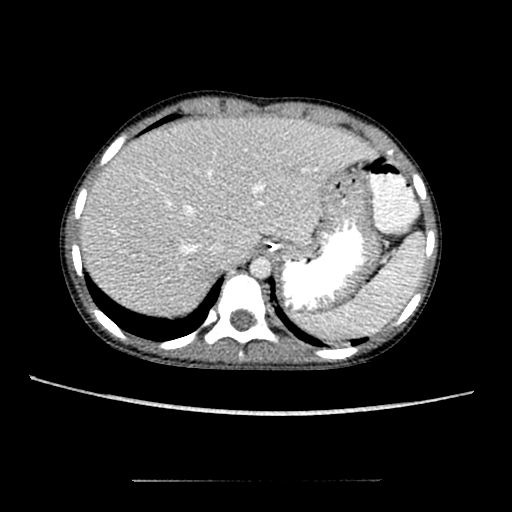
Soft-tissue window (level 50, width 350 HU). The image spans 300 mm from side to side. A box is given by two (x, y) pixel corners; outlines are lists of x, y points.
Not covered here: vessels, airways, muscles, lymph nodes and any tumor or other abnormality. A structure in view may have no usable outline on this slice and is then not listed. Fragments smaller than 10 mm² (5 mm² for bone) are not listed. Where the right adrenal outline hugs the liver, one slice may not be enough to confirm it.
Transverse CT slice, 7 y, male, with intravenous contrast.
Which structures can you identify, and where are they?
| Structure | Location |
|---|---|
| Liver | outline (236, 117) (310, 121) (358, 138) (377, 155) (350, 163) (326, 180) (317, 223) (305, 243) (296, 243) (277, 234) (263, 235) (235, 266) (221, 269) (213, 276) (188, 312) (153, 315) (121, 303) (96, 283) (84, 260) (82, 219) (94, 183) (119, 152) (147, 134) (193, 120) |
| Right lung | outline (88, 280) (112, 301) (126, 310) (163, 321) (174, 321) (187, 317) (199, 307) (213, 286) (217, 282) (220, 284) (215, 301) (207, 311) (205, 318) (195, 329) (179, 337) (157, 340) (136, 335) (113, 321) (96, 304) (88, 288) |
| Spinal canal | (230, 309)-(256, 330) |
| Esophagus | (261, 237)-(282, 253) |
| Stomach | outline (340, 173) (360, 174) (364, 178) (367, 214) (380, 239) (381, 255) (369, 275) (341, 301) (319, 309) (289, 310) (282, 303) (279, 264) (273, 256) (282, 254) (285, 244) (298, 247) (312, 244) (322, 222) (326, 187) |
| Left lung | outline (279, 310) (295, 327) (308, 338) (300, 338) (289, 329) (278, 314) |
| Spleen | outline (417, 231) (423, 233) (425, 240) (421, 273) (408, 300) (385, 325) (367, 335) (334, 339) (318, 337) (293, 319) (294, 313) (322, 313) (351, 301) (383, 268) (404, 238) |
| Large intestine | outline (380, 156) (389, 158) (401, 169) (415, 194) (419, 208) (419, 216) (413, 227) (409, 231) (395, 236) (380, 232) (374, 225) (372, 216) (367, 166) (369, 161) |
| Bones | (72, 245)-(81, 275); (75, 189)-(86, 217); outline (95, 310) (101, 312) (114, 323) (124, 336) (122, 338) (119, 337) (106, 328) (97, 319) (94, 312); (102, 138)-(123, 163); (161, 333)-(194, 349); outline (239, 275) (253, 279) (258, 284) (265, 309) (265, 325) (276, 340) (252, 338) (241, 342) (228, 335) (220, 337) (212, 343) (206, 341) (206, 335) (220, 319) (218, 305) (224, 287) (230, 279) with a hole (242, 307) (251, 311) (258, 320) (258, 323) (246, 331) (239, 332) (230, 324) (229, 315) (233, 310); (205, 310)-(216, 324); (317, 347)-(356, 359); outline (416, 294) (418, 294) (420, 297) (417, 305) (403, 321) (398, 323) (397, 322) (402, 312); (413, 175)-(425, 199); (426, 231)-(434, 255) |
| Skin surface | outline (197, 90) (222, 90) (253, 96) (300, 96) (336, 102) (380, 123) (414, 159) (437, 205) (441, 255) (435, 283) (424, 308) (410, 329) (388, 350) (367, 361) (332, 369) (269, 371) (181, 367) (119, 351) (104, 342) (83, 319) (72, 300) (60, 262) (60, 227) (68, 199) (96, 153) (127, 121) (162, 100) |